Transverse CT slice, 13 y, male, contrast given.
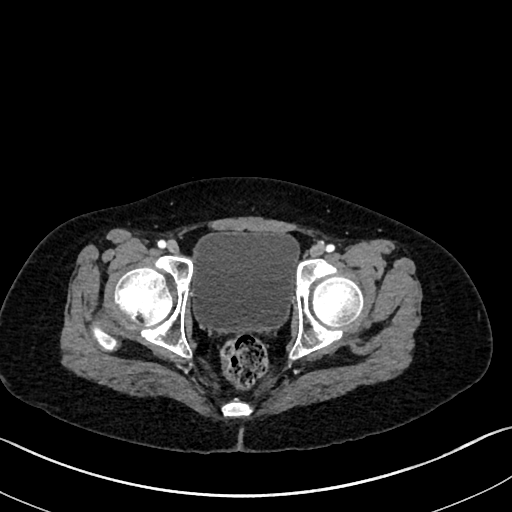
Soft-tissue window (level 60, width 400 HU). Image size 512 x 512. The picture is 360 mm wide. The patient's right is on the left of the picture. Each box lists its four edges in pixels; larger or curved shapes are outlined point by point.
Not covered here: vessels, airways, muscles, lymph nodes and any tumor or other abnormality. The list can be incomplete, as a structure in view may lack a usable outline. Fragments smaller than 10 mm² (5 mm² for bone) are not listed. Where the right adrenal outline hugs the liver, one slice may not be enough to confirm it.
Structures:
- Urinary bladder: outline (220, 232) (284, 233) (298, 243) (289, 311) (279, 327) (226, 332) (204, 327) (197, 320) (193, 310) (194, 252) (202, 237)
- Rectum: left=219, top=333, right=268, bottom=390
- Right femoral head: outline (95, 326) (110, 335) (114, 339) (115, 344) (112, 349) (107, 349) (99, 343) (92, 331) (92, 328); outline (138, 268) (148, 268) (158, 272) (163, 277) (171, 297) (171, 306) (166, 315) (159, 322) (150, 326) (140, 326) (129, 322) (119, 311) (114, 301) (115, 290) (121, 277) (127, 272)
- Left femoral head: left=313, top=278, right=361, bottom=326
- Other bones: outline (163, 256) (185, 258) (192, 263) (192, 274) (187, 285) (187, 298) (183, 318) (184, 336) (190, 348) (188, 357) (177, 354) (166, 347) (147, 340) (141, 333) (145, 329) (154, 329) (161, 325) (170, 318) (176, 309) (178, 302) (176, 280) (170, 272) (157, 267) (155, 264); left=223, top=402, right=250, bottom=415; outline (307, 260) (323, 260) (336, 270) (333, 273) (317, 277) (310, 283) (307, 308) (311, 316) (321, 326) (331, 331) (339, 330) (341, 331) (341, 336) (323, 347) (293, 359) (290, 357) (290, 351) (296, 343) (299, 329) (298, 301) (296, 297) (297, 269) (301, 262)
- Skin surface: outline (228, 176) (271, 178) (313, 188) (396, 220) (442, 246) (473, 282) (489, 320) (492, 350) (483, 375) (429, 413) (389, 431) (361, 439) (317, 449) (203, 455) (139, 447) (77, 429) (22, 402) (1, 385) (1, 301) (28, 257) (51, 231) (88, 212) (134, 202) (192, 180)